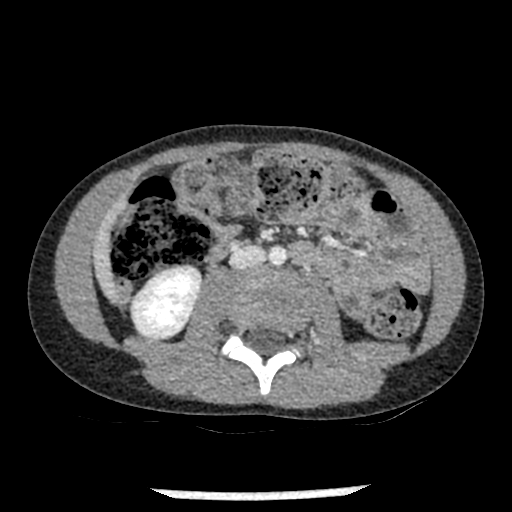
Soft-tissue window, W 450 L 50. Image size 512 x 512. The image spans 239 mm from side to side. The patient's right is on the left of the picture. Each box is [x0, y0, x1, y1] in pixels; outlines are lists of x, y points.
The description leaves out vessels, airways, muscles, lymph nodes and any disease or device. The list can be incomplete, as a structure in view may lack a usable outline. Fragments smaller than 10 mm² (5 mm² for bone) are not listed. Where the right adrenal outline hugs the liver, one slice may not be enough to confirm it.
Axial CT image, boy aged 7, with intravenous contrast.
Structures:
[{"structure": "liver", "location": ["outline 125,194 126,200 119,210 109,233 107,249 108,264 117,299 117,306 115,306 106,298 100,288 94,270 92,252 94,238 98,226 110,208"], "area": "about 3.3 cm² on this slice"},
{"structure": "large intestine", "location": ["outline 259,148 288,150 347,166 367,180 368,190 350,201 292,209 277,223 254,215 215,217 203,212 194,200 178,197 174,201 175,207 194,216 213,232 205,261 196,266 179,263 151,274 122,309 109,248 118,216 137,182 150,172 166,173 195,158 223,155 243,160", "outline 400,287 413,290 423,297 423,311 419,326 414,333 403,339 384,340 377,338 366,328 366,312 376,294"], "area": "about 44.5 cm² on this slice"},
{"structure": "right kidney", "location": ["outline 180,265 190,265 201,275 201,286 191,311 183,327 173,336 159,340 144,337 137,331 131,318 132,301 151,277"], "area": "about 8.3 cm² on this slice"},
{"structure": "small intestine", "location": ["outline 178,199 184,199 193,202 200,212 209,216 220,224 242,225 242,228 229,244 229,253 227,256 218,261 207,264 207,260 215,238 214,230 211,226 198,219 195,214 187,213 180,210 176,205 176,201", "outline 373,188 390,191 419,218 429,249 431,280 426,295 405,285 373,293 363,316 357,319 340,308 327,278 317,267 312,264 296,266 290,261 286,245 288,240 302,239 332,247 349,256 362,257 373,253 372,243 342,231 313,224 286,224 282,220 295,210 354,202"], "area": "about 26.0 cm² on this slice"},
{"structure": "skeleton", "location": ["outline 232,336 237,336 244,346 255,352 261,359 261,364 263,366 265,366 268,360 277,353 290,351 295,354 295,350 299,354 295,355 295,359 291,363 282,365 276,371 272,378 269,391 266,394 263,394 260,391 258,377 252,369 244,362 231,358 226,353 223,353 222,349 224,345"]},
{"structure": "outer skin contour", "location": ["outline 222,124 297,126 347,136 412,166 450,199 464,219 477,248 483,276 483,309 469,354 443,385 410,405 353,419 186,415 151,411 108,399 75,382 51,361 30,320 28,278 36,245 54,210 82,179 110,160 170,134"]}]